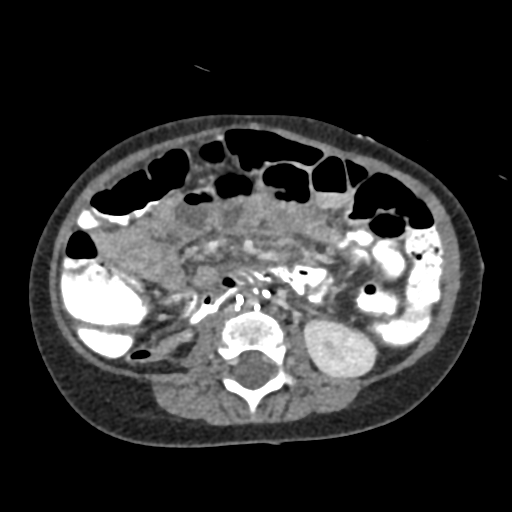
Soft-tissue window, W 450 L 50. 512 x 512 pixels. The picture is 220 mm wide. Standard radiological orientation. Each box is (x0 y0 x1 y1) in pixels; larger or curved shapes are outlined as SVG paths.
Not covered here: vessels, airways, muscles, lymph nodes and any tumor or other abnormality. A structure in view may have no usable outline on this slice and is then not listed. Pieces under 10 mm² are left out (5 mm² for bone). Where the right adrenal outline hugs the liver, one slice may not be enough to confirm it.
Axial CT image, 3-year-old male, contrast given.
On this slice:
Large intestine: outline M173 146L186 148L192 156L188 184L130 223L89 230L104 260L116 270L138 280L149 297V307L134 346H153L162 338L189 327L195 330V336L178 344L170 356L131 365L121 357L109 359L92 351L78 337L62 300L63 247L95 190L110 185Z; outline M238 126L276 131L321 148L325 151V155L310 168L290 161L275 162L263 166L255 175L241 171L231 162L211 166L197 158L196 149L200 143L217 136L226 128Z; outline M417 193L431 206L440 231L443 248L441 294L435 313L420 337L402 348L385 347L378 345L366 330L364 326L370 315L356 307L355 298L360 286L370 279L380 280L399 290L404 287L413 266L405 251L406 222Z; 45.8 cm². Small intestine: outline M329 155L360 160L401 178L413 189L403 232V253L408 266L396 281H390L374 269L348 261L325 243L305 237L207 234L187 244L177 255L189 275L199 263L213 264L229 271L302 261L323 265L335 279L331 290L316 300L306 299L289 285L278 281L251 285L230 298L210 318L190 324L180 317L182 303L163 305L164 291L159 286L109 263L92 233L94 229L127 226L174 194L199 188L228 171L256 177L266 166L282 163L310 169Z; 52.4 cm². Left kidney at outline M311 319L335 322L363 333L376 348V356L371 368L367 372L353 377H335L323 372L310 356L304 338V328Z; 5.9 cm². The bones are at (218 310 285 364); outline M280 370L291 380V382L290 383L285 381L279 388L266 393L259 400L253 411H251L248 402L242 396L230 391L226 388L224 384L225 379H231L246 389L255 390L274 378L279 373Z. The skin surface is at outline M203 115L238 118L298 116L333 124L376 140L417 163L435 176L459 202L471 223L482 258L479 306L456 361L438 385L411 410L381 426L340 437L269 444L162 447L133 443L101 431L76 412L62 395L40 354L29 308L30 269L50 216L78 177L114 145L148 128Z.